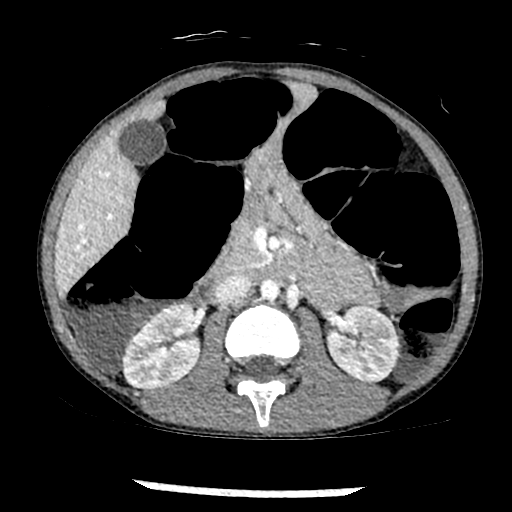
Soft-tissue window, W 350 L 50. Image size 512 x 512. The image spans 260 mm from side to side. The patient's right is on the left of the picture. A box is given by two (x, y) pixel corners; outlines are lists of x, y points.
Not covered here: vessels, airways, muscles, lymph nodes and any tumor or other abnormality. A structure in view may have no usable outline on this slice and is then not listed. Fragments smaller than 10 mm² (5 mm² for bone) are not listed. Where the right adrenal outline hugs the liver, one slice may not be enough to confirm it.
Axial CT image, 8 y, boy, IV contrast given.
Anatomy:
Liver: outline (116, 127) (115, 151) (137, 177) (129, 223) (122, 235) (60, 297) (54, 259) (62, 214) (86, 162); (131, 100)-(163, 118). The large intestine is at outline (238, 75) (285, 82) (294, 94) (293, 108) (278, 121) (273, 133) (241, 162) (245, 201) (216, 259) (183, 299) (163, 307) (129, 338) (122, 351) (120, 369) (115, 373) (104, 373) (91, 362) (70, 329) (63, 311) (64, 299) (74, 283) (130, 227) (140, 176) (163, 155) (167, 147) (167, 98) (175, 90) (195, 82); outline (327, 86) (348, 90) (389, 117) (403, 137) (400, 164) (428, 172) (445, 186) (455, 212) (461, 254) (459, 274) (451, 287) (416, 289) (386, 280) (367, 258) (323, 223) (285, 168) (281, 144) (287, 123); outline (434, 297) (448, 297) (453, 302) (453, 321) (447, 339) (424, 371) (408, 381) (399, 381) (394, 376) (400, 352) (397, 317) (408, 306). Gallbladder at (116, 117)-(164, 165). Right kidney: outline (176, 304) (186, 304) (193, 310) (190, 323) (177, 338) (197, 338) (199, 355) (194, 365) (183, 376) (166, 385) (146, 388) (130, 384) (123, 372) (126, 348) (149, 321). Duodenum: outline (216, 266) (222, 266) (230, 270) (231, 273) (226, 275) (217, 284) (209, 302) (203, 305) (196, 305) (190, 303) (188, 301) (188, 298) (195, 286) (209, 270); (244, 259)-(289, 281). The pancreas is at outline (241, 217) (244, 217) (251, 225) (254, 246) (258, 250) (268, 254) (270, 259) (263, 265) (248, 267) (242, 270) (235, 270) (223, 265) (221, 263) (221, 259) (231, 240) (236, 224). Spinal canal at (244, 355)-(278, 380). The small intestine is at outline (290, 82) (311, 84) (316, 91) (283, 126) (279, 161) (316, 218) (361, 260) (376, 286) (413, 291) (452, 289) (454, 292) (425, 297) (395, 310) (352, 303) (332, 312) (321, 312) (311, 303) (291, 274) (290, 263) (279, 256) (278, 236) (244, 215) (251, 186) (245, 161) (270, 139) (280, 121) (296, 107) (297, 96); (402, 152)-(420, 168). The left kidney is at outline (354, 306) (365, 306) (383, 314) (391, 322) (396, 333) (395, 362) (391, 371) (377, 381) (367, 381) (349, 374) (337, 365) (327, 348) (328, 332) (337, 330) (341, 318). Skeleton: outline (260, 305) (281, 312) (293, 324) (299, 340) (299, 347) (295, 354) (289, 357) (277, 357) (260, 353) (235, 358) (228, 352) (226, 337) (233, 321) (242, 312); outline (244, 380) (252, 380) (256, 383) (261, 384) (277, 380) (285, 386) (285, 391) (282, 394) (278, 394) (271, 403) (268, 414) (268, 422) (265, 426) (260, 425) (257, 419) (256, 410) (249, 397) (246, 394) (240, 395) (237, 391) (238, 384). Outer skin contour: outline (214, 62) (311, 63) (355, 80) (423, 125) (447, 153) (467, 189) (477, 218) (482, 254) (481, 293) (473, 327) (454, 364) (432, 388) (375, 424) (316, 439) (235, 439) (167, 431) (140, 419) (86, 379) (65, 357) (52, 335) (38, 286) (36, 253) (42, 213) (60, 169) (90, 130) (121, 104) (171, 74).